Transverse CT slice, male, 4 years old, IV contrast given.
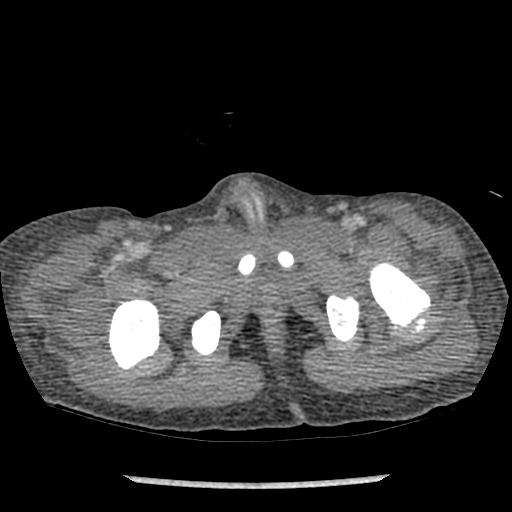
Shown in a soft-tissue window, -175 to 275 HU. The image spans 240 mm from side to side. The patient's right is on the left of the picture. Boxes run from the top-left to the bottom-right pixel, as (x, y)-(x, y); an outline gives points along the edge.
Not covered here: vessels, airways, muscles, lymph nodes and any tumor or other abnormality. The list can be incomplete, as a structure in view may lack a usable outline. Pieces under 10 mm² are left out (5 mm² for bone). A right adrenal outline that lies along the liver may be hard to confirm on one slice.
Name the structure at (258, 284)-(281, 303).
Prostate.
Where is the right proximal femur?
Outline (136, 297) (151, 298) (157, 302) (161, 318) (160, 342) (148, 365) (139, 369) (122, 369) (117, 366) (108, 348) (108, 333) (117, 305) (124, 300).
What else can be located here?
- Left proximal femur: outline (379, 262) (395, 263) (425, 289) (431, 307) (429, 314) (417, 329) (397, 329) (374, 301) (368, 288) (367, 278) (371, 267)
- Other bones: (191, 311)-(220, 355); (238, 254)-(255, 274); (278, 251)-(293, 267); (326, 295)-(359, 341)
- Skin surface: outline (239, 173) (263, 174) (320, 194) (417, 193) (435, 198) (455, 210) (486, 247) (508, 293) (495, 344) (473, 388) (461, 399) (408, 421) (248, 432) (157, 431) (116, 425) (66, 411) (48, 401) (22, 359) (1, 302) (1, 236) (38, 218) (78, 208) (106, 206) (137, 214) (162, 212) (196, 200) (224, 178)